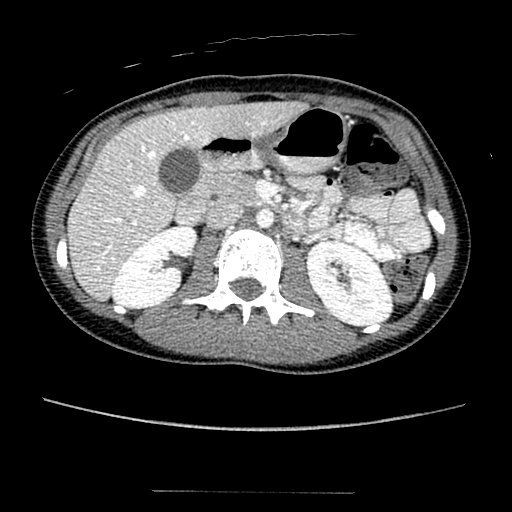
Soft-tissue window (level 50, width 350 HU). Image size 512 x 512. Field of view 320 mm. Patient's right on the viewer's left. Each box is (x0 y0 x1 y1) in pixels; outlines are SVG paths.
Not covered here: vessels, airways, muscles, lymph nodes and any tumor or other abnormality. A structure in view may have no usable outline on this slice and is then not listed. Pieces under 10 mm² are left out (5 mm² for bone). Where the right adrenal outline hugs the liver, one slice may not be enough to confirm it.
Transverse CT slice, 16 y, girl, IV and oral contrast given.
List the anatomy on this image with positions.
| Label | Position |
|---|---|
| Vertebral canal | outline M240 277H252L258 280L262 285L261 293L252 299H245L237 295L232 290L231 285L235 279Z |
| Liver | outline M278 101L303 102L307 106L266 134H214L197 145L178 143L167 148L157 161L155 179L159 189L174 200L170 221L126 256L113 276L105 301L93 298L81 287L69 254L68 216L100 151L114 135L139 120L161 113Z |
| Gallbladder | outline M177 146H186L194 150L199 158L201 169L199 179L193 187L180 195H172L166 192L160 185L157 169L164 154L168 150Z |
| Stomach | outline M312 107L330 108L343 116L346 137L339 158L331 166L306 175L289 174L266 163L258 153V140L280 130Z |
| Pancreas | outline M203 173L254 174L255 191L262 200V204L258 206L227 202L215 206L211 205L208 196V187L206 184L200 182V178Z |
| Duodenum | outline M200 184L205 185L207 189L205 212L202 219L196 224L176 223L174 220L175 213L180 199L188 191Z; outline M215 136L249 138L253 141L255 152L262 166L258 169L239 171H212L206 169L201 160L200 147L203 142Z; outline M286 213L298 215L305 220V229L302 234L290 232L284 228L282 224V216Z |
| Small bowel | outline M314 175L333 178L347 195L353 197L412 187L431 232L430 245L422 251L381 261L342 238L306 244L308 218L313 204L303 193L290 187L285 179Z |
| Large bowel | outline M359 120L373 122L404 159L409 176L403 184L362 195L351 194L344 188L341 176L348 135L352 125Z; outline M422 254L429 258L425 273L413 301L410 304L401 307L394 301L392 290L384 273L383 266L387 262L393 260Z |
| Right kidney | outline M177 226L191 227L196 233L195 243L186 256H170L164 262L167 267L179 269L181 273L179 287L166 300L152 307L135 308L116 303L112 299V288L124 262L146 241Z |
| Left kidney | outline M330 240L355 246L377 265L392 300L391 313L385 320L370 325L347 323L335 317L323 304L310 282L307 257L315 245Z |
| Bone | (57 241 67 266); (114 305 125 313); outline M241 229H248L266 237L280 254V295L288 302L312 310L313 315L287 311L273 323L263 305H252L249 317L244 323L242 306L238 303H231L219 310L210 309L202 303L185 302L208 296L215 290L219 276V268L215 262L222 245L227 236Z with a hole M240 275L254 276L266 287L265 291L251 301L239 298L228 287V282Z; (364 324 379 332); (423 273 435 299); outline M430 210H435L443 219L444 230L442 233H440L432 225L428 217V212Z |
| Body surface (skin) | outline M212 74H311L336 78L391 98L419 121L459 189L471 241L467 271L456 298L420 339L394 355L362 367L323 375H290L243 365L175 363L129 353L85 332L54 302L34 261L31 226L38 194L58 156L90 120L111 106L173 82Z |